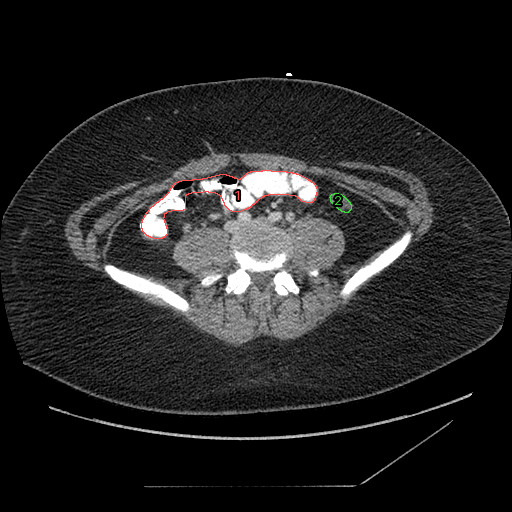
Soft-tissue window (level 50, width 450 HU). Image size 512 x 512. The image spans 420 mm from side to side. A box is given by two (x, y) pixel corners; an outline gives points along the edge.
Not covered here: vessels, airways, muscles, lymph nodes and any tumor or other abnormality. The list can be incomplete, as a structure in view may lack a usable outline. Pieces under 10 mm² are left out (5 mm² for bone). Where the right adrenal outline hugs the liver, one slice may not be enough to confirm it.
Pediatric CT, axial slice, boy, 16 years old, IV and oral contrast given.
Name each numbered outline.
1: small intestine
2: large intestine
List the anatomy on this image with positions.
Small intestine: outline (262, 170) (292, 172) (307, 178) (317, 188) (314, 200) (305, 202) (294, 195) (269, 194) (246, 209) (231, 211) (214, 192) (192, 192) (185, 196) (185, 209) (172, 210) (164, 214) (167, 228) (164, 237) (153, 238) (142, 231) (141, 222) (145, 213) (175, 182) (219, 174) (239, 179) (247, 172); 30.8 cm². Large intestine: outline (334, 193) (341, 194) (350, 202) (351, 209) (348, 212) (341, 211) (330, 201) (329, 197) (331, 194); 2.0 cm². Bones at outline (108, 266) (112, 266) (123, 272) (138, 276) (153, 284) (162, 286) (170, 290) (182, 298) (187, 303) (187, 307) (185, 309) (179, 309) (167, 303) (161, 297) (154, 293) (145, 293) (120, 283) (108, 273) (106, 269); (203, 276)-(217, 284); outline (238, 252) (245, 253) (256, 261) (267, 262) (277, 255) (282, 255) (284, 257) (284, 260) (279, 267) (272, 269) (260, 271) (247, 269) (245, 271) (249, 277) (249, 283) (246, 288) (240, 293) (229, 292) (226, 289) (228, 284) (228, 277) (240, 268) (240, 265) (236, 258) (236, 254); outline (279, 272) (285, 272) (291, 277) (297, 287) (296, 292) (291, 291) (283, 295) (276, 290) (274, 278); outline (406, 235) (409, 236) (409, 240) (399, 255) (387, 265) (373, 273) (348, 293) (343, 292) (343, 289) (348, 281) (360, 269) (370, 265) (381, 254). Skin surface at outline (262, 77) (325, 82) (369, 96) (428, 128) (477, 168) (497, 194) (510, 221) (510, 290) (495, 335) (466, 357) (376, 397) (319, 409) (235, 417) (186, 417) (121, 407) (76, 391) (29, 367) (14, 338) (2, 295) (0, 239) (4, 213) (36, 165) (79, 124) (123, 100) (187, 84).